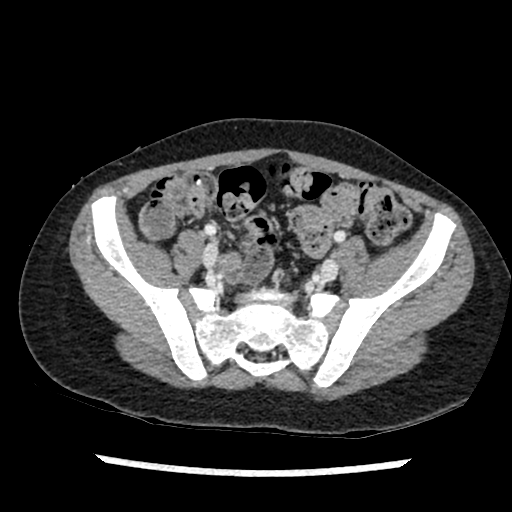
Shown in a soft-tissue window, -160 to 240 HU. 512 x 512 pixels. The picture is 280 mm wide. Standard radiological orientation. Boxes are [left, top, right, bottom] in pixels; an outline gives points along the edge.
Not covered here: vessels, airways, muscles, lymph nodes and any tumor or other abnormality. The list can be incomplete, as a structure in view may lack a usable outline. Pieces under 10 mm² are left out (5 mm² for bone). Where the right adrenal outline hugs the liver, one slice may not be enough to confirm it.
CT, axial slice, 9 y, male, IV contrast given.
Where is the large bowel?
Outline 273,160 326,172 337,182 366,180 386,186 393,191 396,200 411,211 413,223 393,242 382,247 369,241 358,224 350,229 336,228 330,251 323,257 314,258 302,250 298,237 288,227 287,211 294,199 276,187 272,187 247,215 233,222 226,221 216,207 218,173 232,165 259,165.
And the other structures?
- Small bowel: outline 187,171 205,171 215,178 213,210 205,212 200,218 179,217 176,220 176,232 171,237 159,240 147,239 140,231 137,215 139,206 152,183 162,176; outline 255,214 265,215 275,230 278,245 271,251 273,267 268,277 257,285 246,286 229,283 219,271 213,268 214,262 221,252 231,250 237,245 237,240 244,228 242,221
- Bone: outline 111,196 115,197 115,222 120,239 135,270 152,286 178,290 176,297 185,310 197,354 205,370 206,374 201,379 189,377 178,366 151,308 141,294 103,256 96,243 92,204 102,197; [189, 287, 221, 311]; outline 267,302 275,306 279,304 297,320 316,320 323,324 327,340 319,358 303,369 291,360 280,369 264,375 252,374 230,357 213,363 196,336 196,323 207,314 227,317 242,306 with a hole 239,341 245,341 260,350 281,342 288,348 291,358 288,361 254,364 235,353; [253, 292, 283, 299]; [310, 293, 338, 317]; outline 437,213 446,216 455,224 437,269 423,283 391,303 380,314 361,341 347,368 334,381 325,387 318,385 314,378 326,357 342,317 350,306 349,300 372,298 387,291 406,272 421,251
- Body surface (skin): outline 230,118 312,120 350,128 378,142 443,185 476,214 510,267 510,298 487,363 460,405 401,429 334,437 297,436 269,429 192,429 121,413 63,388 42,370 24,339 18,300 28,254 54,206 77,181 97,168 187,128